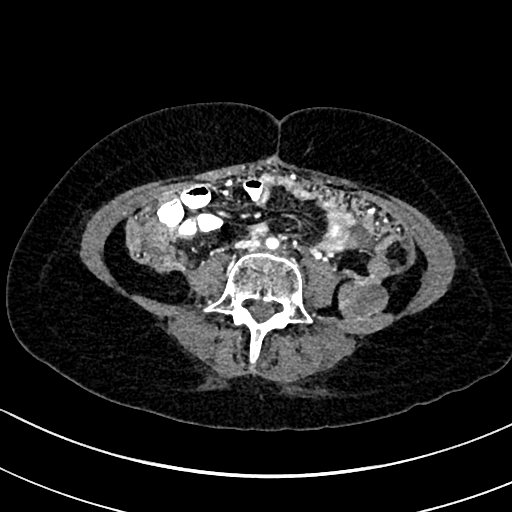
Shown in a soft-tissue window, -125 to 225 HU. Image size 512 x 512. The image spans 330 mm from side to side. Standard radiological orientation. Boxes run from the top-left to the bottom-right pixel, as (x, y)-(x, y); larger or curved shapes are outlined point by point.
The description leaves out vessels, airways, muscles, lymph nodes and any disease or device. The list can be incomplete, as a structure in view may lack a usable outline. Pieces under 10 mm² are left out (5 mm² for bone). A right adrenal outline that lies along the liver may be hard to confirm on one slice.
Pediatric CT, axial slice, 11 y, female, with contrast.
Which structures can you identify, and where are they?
| Structure | Location |
|---|---|
| Large intestine | (141, 221)-(169, 254); (367, 258)-(389, 275) |
| Small intestine | outline (197, 183) (204, 184) (209, 188) (211, 193) (210, 201) (199, 209) (191, 209) (185, 206) (184, 218) (193, 218) (198, 214) (207, 212) (221, 218) (223, 224) (212, 232) (203, 233) (198, 231) (193, 239) (189, 240) (177, 237) (172, 241) (168, 229) (156, 217) (156, 209) (166, 200) (178, 197) (182, 190); outline (263, 173) (275, 176) (284, 175) (307, 191) (318, 192) (325, 199) (329, 197) (336, 199) (353, 215) (356, 237) (355, 247) (339, 252) (320, 250) (317, 246) (326, 234) (328, 227) (327, 214) (317, 205) (316, 200) (302, 201) (290, 193) (283, 185) (275, 185) (271, 189) (264, 205) (257, 204) (242, 184) (245, 179) (258, 177); (246, 222)-(268, 238) |
| Bones | outline (250, 254) (268, 254) (294, 263) (302, 281) (301, 303) (310, 318) (307, 322) (289, 322) (283, 327) (269, 330) (264, 335) (259, 353) (253, 361) (250, 359) (249, 328) (243, 323) (236, 324) (229, 313) (207, 310) (221, 298) (235, 264) with a hole (247, 298) (267, 301) (272, 299) (279, 302) (283, 309) (265, 322) (259, 323) (241, 305) |
| Skin surface | outline (201, 102) (243, 103) (276, 115) (318, 106) (358, 110) (397, 122) (444, 152) (477, 192) (510, 253) (510, 363) (461, 391) (376, 423) (311, 432) (263, 433) (205, 429) (124, 407) (86, 391) (32, 356) (15, 336) (6, 308) (8, 268) (28, 222) (71, 166) (102, 138) (151, 112) |